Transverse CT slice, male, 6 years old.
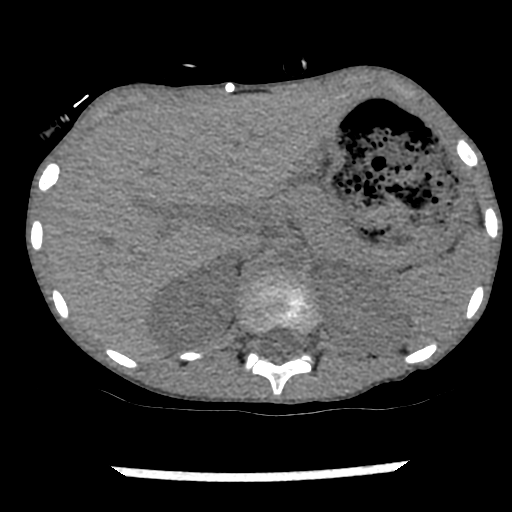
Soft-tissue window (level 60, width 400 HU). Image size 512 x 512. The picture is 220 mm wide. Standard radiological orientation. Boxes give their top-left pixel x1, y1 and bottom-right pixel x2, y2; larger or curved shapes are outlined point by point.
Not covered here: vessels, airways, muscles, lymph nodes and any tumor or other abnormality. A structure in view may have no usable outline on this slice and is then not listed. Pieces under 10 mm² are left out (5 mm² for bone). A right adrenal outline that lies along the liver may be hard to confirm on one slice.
Structures:
Spinal canal at x1=258 y1=327 x2=299 y2=365. The liver is at outline [347, 83, 361, 84, 364, 94, 348, 103, 328, 123, 271, 193, 239, 204, 172, 201, 168, 206, 168, 218, 234, 234, 252, 233, 257, 237, 258, 247, 253, 253, 238, 250, 216, 256, 174, 276, 153, 295, 146, 309, 146, 329, 165, 359, 136, 360, 94, 341, 79, 328, 50, 267, 45, 220, 63, 168, 101, 123, 126, 108, 149, 102, 216, 102, 239, 97, 291, 94]. Spleen at outline [470, 226, 484, 229, 490, 241, 485, 272, 471, 292, 458, 324, 437, 341, 409, 351, 410, 315, 389, 287, 406, 270, 448, 255]. Stomach: outline [368, 93, 382, 93, 395, 98, 440, 132, 467, 175, 478, 213, 477, 221, 468, 224, 444, 253, 405, 269, 386, 285, 348, 262, 359, 252, 361, 245, 343, 226, 320, 185, 297, 181, 282, 188, 328, 126, 350, 104]. Pancreas: outline [304, 183, 313, 184, 321, 189, 345, 232, 358, 243, 359, 248, 354, 253, 343, 259, 320, 259, 311, 252, 301, 230, 296, 225, 286, 221, 273, 221, 270, 218, 266, 212, 266, 202, 284, 190]. The right kidney is at outline [215, 260, 229, 262, 237, 275, 229, 327, 220, 336, 199, 347, 177, 352, 164, 349, 150, 332, 148, 316, 152, 301, 172, 280]. Left kidney at outline [325, 263, 351, 268, 368, 276, 406, 311, 408, 332, 400, 349, 379, 353, 359, 352, 339, 340, 326, 320, 314, 280, 315, 268]. Bones at x1=31 y1=221 x2=42 y2=249; x1=39 y1=164 x2=59 y2=190; x1=53 y1=291 x2=68 y2=317; x1=107 y1=350 x2=135 y2=367; x1=180 y1=352 x2=199 y2=360; outline [250, 354, 255, 354, 259, 359, 278, 366, 295, 359, 300, 359, 303, 356, 308, 356, 309, 359, 306, 361, 310, 365, 310, 370, 307, 372, 297, 373, 290, 376, 286, 380, 281, 391, 276, 394, 274, 393, 270, 381, 265, 376, 256, 374, 252, 371, 251, 368, 246, 367, 248, 356]; x1=287 y1=298 x2=302 y2=317; x1=406 y1=344 x2=436 y2=362; x1=457 y1=140 x2=477 y2=166; x1=467 y1=287 x2=483 y2=317; x1=485 y1=208 x2=497 y2=237. The skin surface is at outline [350, 66, 377, 66, 412, 80, 459, 125, 483, 157, 501, 216, 501, 247, 487, 304, 469, 332, 444, 357, 420, 371, 351, 399, 305, 405, 198, 403, 173, 399, 127, 381, 83, 351, 60, 326, 40, 290, 26, 245, 26, 212, 32, 182, 44, 157, 90, 103, 113, 88, 140, 80, 172, 85, 220, 82, 253, 85, 285, 78, 307, 78].